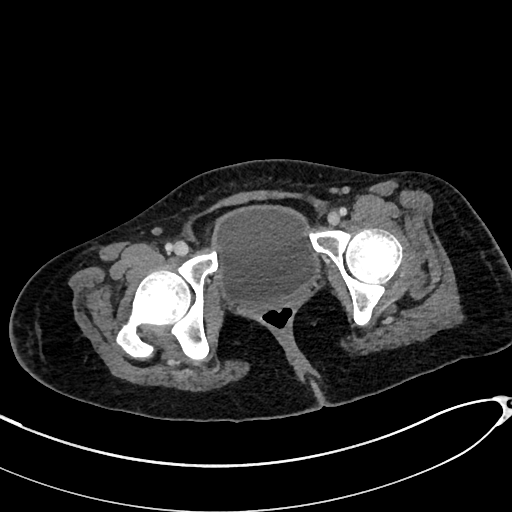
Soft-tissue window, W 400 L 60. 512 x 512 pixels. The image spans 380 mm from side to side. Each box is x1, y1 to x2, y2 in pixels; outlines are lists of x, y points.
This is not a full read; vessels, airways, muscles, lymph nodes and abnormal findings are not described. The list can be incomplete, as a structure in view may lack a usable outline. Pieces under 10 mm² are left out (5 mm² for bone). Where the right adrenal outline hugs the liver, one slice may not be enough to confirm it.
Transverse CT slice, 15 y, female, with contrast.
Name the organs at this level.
Upper right femur, bladder, rectum and head of the left femur.
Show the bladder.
Outline [248, 205, 283, 205, 305, 217, 307, 240, 319, 257, 319, 273, 311, 286, 272, 303, 233, 302, 222, 296, 215, 283, 220, 260, 211, 245, 214, 223, 220, 215].
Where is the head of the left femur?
Outline [369, 228, 377, 228, 389, 232, 395, 237, 402, 248, 402, 258, 399, 266, 392, 276, 382, 284, 369, 283, 357, 278, 350, 271, 346, 262, 346, 250, 350, 241, 360, 231].
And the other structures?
Upper right femur: outline [157, 270, 172, 272, 185, 281, 190, 292, 189, 306, 182, 317, 174, 323, 139, 323, 135, 327, 136, 335, 153, 349, 148, 355, 135, 357, 129, 355, 121, 347, 116, 341, 116, 337, 130, 318, 134, 296, 141, 281]
Rectum: outline [281, 304, 292, 305, 294, 308, 291, 317, 292, 340, 286, 344, 279, 343, 270, 328, 263, 323, 258, 317, 258, 314, 266, 308]
Remaining bones: outline [212, 252, 217, 257, 217, 267, 214, 271, 208, 273, 203, 281, 202, 322, 208, 351, 203, 358, 193, 359, 184, 352, 172, 332, 173, 325, 183, 317, 196, 298, 192, 286, 179, 274, 178, 269, 188, 260]; outline [329, 230, 340, 230, 348, 234, 351, 238, 345, 250, 345, 262, 349, 271, 363, 282, 381, 285, 383, 287, 383, 293, 372, 308, 369, 319, 364, 324, 359, 324, 354, 320, 352, 297, 338, 267, 326, 253, 317, 251, 310, 240, 311, 234]
Body surface (skin): outline [266, 159, 301, 160, 372, 174, 421, 172, 454, 187, 483, 221, 510, 262, 511, 346, 488, 355, 461, 359, 346, 405, 325, 407, 292, 417, 242, 423, 167, 421, 104, 409, 54, 391, 20, 364, 10, 342, 10, 317, 20, 292, 43, 265, 130, 220, 195, 176, 232, 164]